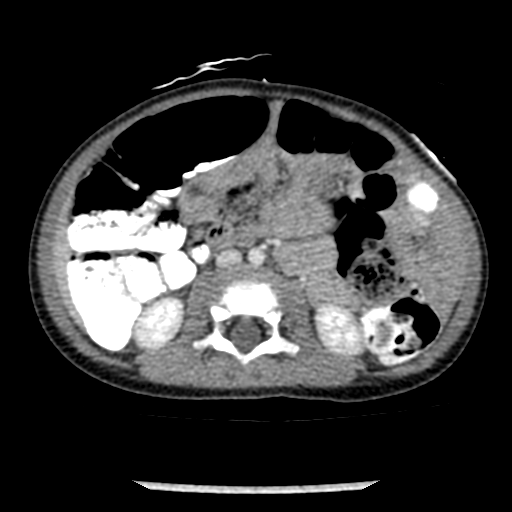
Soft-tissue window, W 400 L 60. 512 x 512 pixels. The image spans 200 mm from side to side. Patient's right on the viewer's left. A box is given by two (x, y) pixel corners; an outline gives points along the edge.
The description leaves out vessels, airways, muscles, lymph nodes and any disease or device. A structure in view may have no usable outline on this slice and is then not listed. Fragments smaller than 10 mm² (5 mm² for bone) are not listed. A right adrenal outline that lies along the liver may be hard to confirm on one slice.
CT, axial slice, male, younger than 2 years, with intravenous and oral contrast.
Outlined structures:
Liver: outline (72, 188) (73, 190) (71, 201) (65, 221) (65, 238) (68, 246) (68, 253) (65, 261) (65, 277) (69, 296) (79, 316) (85, 330) (84, 331) (76, 324) (64, 305) (56, 284) (52, 261) (53, 239) (56, 224) (66, 197)
Small intestine: outline (281, 98) (308, 102) (377, 131) (423, 173) (451, 207) (467, 234) (470, 263) (455, 306) (445, 323) (440, 311) (428, 301) (422, 283) (404, 268) (390, 240) (389, 221) (349, 193) (341, 192) (331, 201) (330, 239) (333, 272) (359, 300) (357, 313) (337, 301) (312, 305) (305, 293) (305, 279) (300, 275) (287, 275) (276, 264) (273, 251) (280, 242) (276, 237) (261, 236) (251, 246) (216, 249) (205, 237) (190, 235) (191, 228) (182, 221) (182, 210) (177, 204) (182, 190) (195, 177) (229, 162) (258, 143) (272, 122) (272, 103)
Large intestine: outline (220, 94) (251, 94) (263, 98) (271, 108) (269, 123) (263, 135) (244, 151) (184, 182) (172, 203) (180, 210) (180, 220) (187, 227) (187, 238) (206, 240) (209, 257) (197, 267) (196, 276) (188, 284) (162, 293) (143, 305) (134, 319) (128, 340) (121, 348) (114, 351) (106, 349) (90, 338) (70, 291) (68, 262) (71, 248) (67, 226) (76, 185) (104, 147) (135, 121) (162, 108); outline (342, 195) (349, 196) (385, 220) (387, 238) (401, 268) (421, 286) (425, 300) (441, 319) (442, 329) (434, 343) (407, 361) (386, 366) (369, 351) (359, 319) (362, 301) (336, 272) (332, 207)
Right kidney: outline (168, 296) (180, 299) (183, 304) (183, 319) (178, 331) (167, 343) (160, 347) (147, 350) (139, 348) (133, 339) (134, 327) (139, 316) (152, 303) (160, 298)
Left kidney: outline (322, 304) (337, 304) (347, 309) (353, 315) (359, 324) (363, 335) (364, 348) (362, 352) (354, 356) (344, 356) (335, 353) (322, 343) (315, 323) (316, 310)
Bones: outline (239, 282) (269, 285) (277, 303) (272, 309) (280, 313) (276, 328) (278, 335) (286, 342) (298, 347) (294, 353) (285, 350) (263, 353) (243, 363) (234, 354) (217, 350) (211, 344) (198, 347) (194, 345) (195, 342) (200, 342) (211, 335) (217, 325) (220, 334) (244, 356) (272, 336) (272, 325) (259, 315) (238, 313) (215, 321) (210, 310) (211, 307) (215, 305) (225, 308) (227, 306) (220, 302) (226, 289)
Skin surface: outline (222, 77) (324, 92) (372, 108) (417, 137) (460, 185) (483, 231) (488, 281) (481, 313) (471, 337) (457, 358) (434, 379) (395, 396) (359, 403) (283, 398) (170, 400) (125, 391) (88, 375) (71, 363) (49, 339) (32, 302) (28, 254) (38, 208) (53, 178) (72, 153) (102, 128) (158, 96) (203, 80)